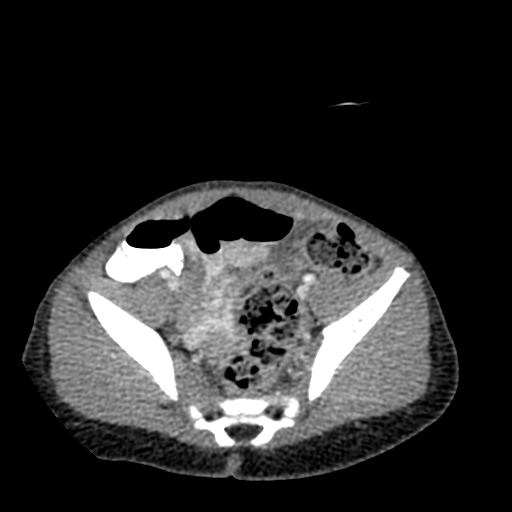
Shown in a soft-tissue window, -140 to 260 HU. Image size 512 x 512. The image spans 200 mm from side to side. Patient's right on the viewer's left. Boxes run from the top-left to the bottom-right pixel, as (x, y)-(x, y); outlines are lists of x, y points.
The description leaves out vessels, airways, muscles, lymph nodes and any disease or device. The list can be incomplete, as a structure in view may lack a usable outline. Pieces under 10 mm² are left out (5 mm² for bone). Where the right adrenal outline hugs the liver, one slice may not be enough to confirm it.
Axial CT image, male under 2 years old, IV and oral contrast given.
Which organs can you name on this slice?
Small bowel and large bowel.
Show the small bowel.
Outline (230, 193) (304, 220) (306, 226) (297, 237) (296, 245) (308, 269) (293, 287) (284, 279) (274, 279) (244, 292) (232, 308) (231, 320) (244, 334) (245, 343) (226, 357) (217, 358) (181, 343) (176, 320) (187, 261) (181, 239) (191, 231) (193, 212).
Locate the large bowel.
Outline (188, 213) (189, 229) (175, 240) (184, 254) (182, 272) (178, 277) (165, 265) (131, 282) (117, 281) (106, 274) (107, 260) (137, 222) (152, 218) (172, 218); outline (274, 282) (282, 282) (296, 292) (314, 315) (316, 324) (311, 330) (312, 340) (292, 353) (269, 389) (256, 394) (239, 394) (218, 375) (222, 365) (249, 342) (247, 334) (235, 321) (235, 311) (250, 291); outline (339, 219) (344, 219) (355, 229) (359, 241) (374, 255) (371, 268) (362, 276) (339, 277) (330, 275) (310, 267) (302, 255) (300, 240) (304, 234) (316, 228) (332, 230).
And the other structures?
- Bone: outline (91, 291) (118, 306) (151, 328) (160, 337) (172, 361) (176, 399) (172, 399) (161, 389) (149, 372) (105, 330) (92, 309) (88, 297) (88, 293); outline (239, 398) (263, 399) (268, 402) (260, 413) (252, 417) (256, 418) (263, 415) (273, 421) (279, 421) (286, 416) (285, 410) (288, 406) (288, 401) (284, 399) (293, 398) (298, 404) (297, 411) (291, 418) (293, 424) (277, 429) (268, 441) (258, 445) (252, 443) (252, 440) (263, 429) (263, 426) (257, 423) (237, 421) (225, 426) (223, 430) (233, 441) (231, 445) (220, 445) (210, 430) (197, 428) (194, 425) (196, 420) (190, 413) (191, 406) (196, 408) (206, 422) (213, 422) (223, 417) (229, 418) (231, 416) (224, 411) (220, 405) (221, 403) (226, 400); outline (397, 267) (402, 268) (409, 275) (386, 310) (340, 362) (340, 367) (335, 369) (326, 387) (311, 400) (308, 393) (311, 368) (324, 338) (323, 330) (378, 290)
- Body surface (skin): outline (208, 181) (268, 181) (299, 188) (383, 229) (413, 253) (437, 296) (458, 361) (455, 392) (449, 405) (434, 422) (403, 443) (351, 467) (312, 477) (273, 481) (190, 476) (111, 460) (93, 452) (65, 426) (40, 393) (25, 359) (28, 335) (45, 292) (61, 270) (97, 236) (173, 190)